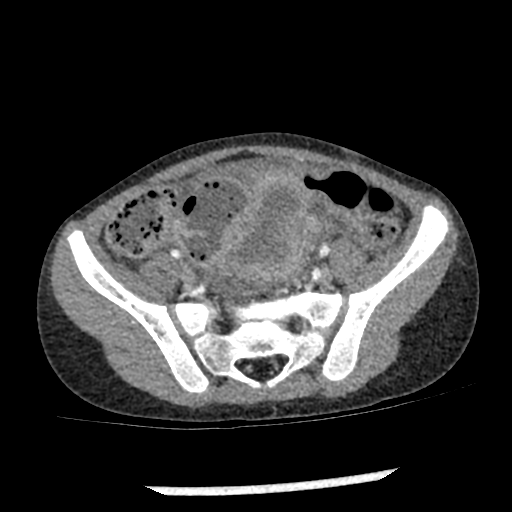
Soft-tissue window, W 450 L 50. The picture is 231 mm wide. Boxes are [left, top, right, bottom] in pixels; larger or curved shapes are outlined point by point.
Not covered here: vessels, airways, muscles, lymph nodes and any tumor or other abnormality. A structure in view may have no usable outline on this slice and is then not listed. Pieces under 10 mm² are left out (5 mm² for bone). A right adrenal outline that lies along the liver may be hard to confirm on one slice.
Transverse CT slice, 4-year-old boy, with intravenous contrast.
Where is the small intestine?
Outline 213,175 228,175 246,185 250,201 245,215 225,242 213,265 205,269 178,247 172,237 172,229 191,186.
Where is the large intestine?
Outline 157,184 175,185 180,196 180,204 167,240 140,259 127,258 113,252 107,246 104,234 110,214 128,196; outline 320,165 355,171 396,196 401,205 403,223 395,243 382,252 370,251 338,223 326,220 320,235 309,245 300,269 289,280 273,287 247,287 220,279 214,272 216,263 248,214 259,186 286,170.
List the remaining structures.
- Skeleton: outline 75,230 83,234 97,261 126,290 145,302 166,307 179,337 207,379 208,383 203,391 190,392 185,389 176,379 159,346 147,330 130,313 86,281 67,239; [175, 303, 213, 335]; outline 303,293 338,293 342,297 334,320 323,328 313,327 307,318 295,312 272,321 294,336 317,332 322,337 323,347 308,363 271,387 267,383 283,370 290,359 284,353 241,357 233,363 243,375 259,383 258,387 207,368 194,346 197,338 206,333 213,338 229,336 243,323 262,321 258,318 242,319 237,314 239,308; outline 430,205 439,210 446,219 447,231 443,239 416,269 375,306 363,330 351,371 341,379 329,379 323,373 323,366 344,321 350,294 373,286 396,266 418,232 424,208
- Outer skin contour: outline 262,132 297,134 341,146 425,182 452,204 471,241 479,284 475,325 459,358 440,378 414,393 350,411 309,417 180,423 119,415 80,398 50,365 37,324 40,271 56,231 90,200 170,152 215,138